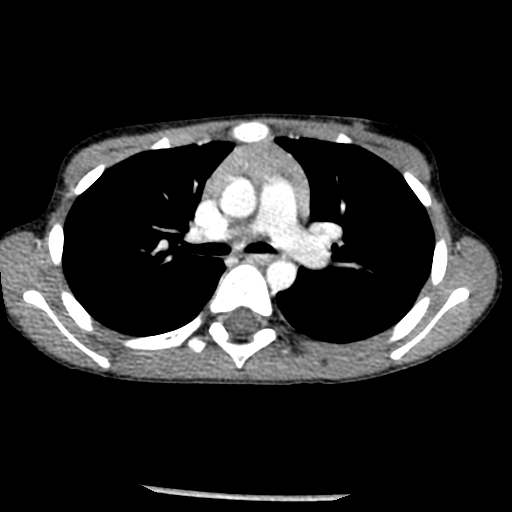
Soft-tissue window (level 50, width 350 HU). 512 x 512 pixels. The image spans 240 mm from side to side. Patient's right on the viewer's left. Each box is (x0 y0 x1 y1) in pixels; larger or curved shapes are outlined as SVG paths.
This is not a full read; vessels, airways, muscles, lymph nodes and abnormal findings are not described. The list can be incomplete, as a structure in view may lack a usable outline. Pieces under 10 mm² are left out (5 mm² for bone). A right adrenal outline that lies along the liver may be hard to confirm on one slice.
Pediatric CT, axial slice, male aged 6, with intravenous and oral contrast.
On this slice:
[{"structure": "right lung", "location": ["outline M216 141L229 142L232 148L205 180L193 216L182 233V239L188 244L216 243L221 244L225 251L219 256L224 269L212 294L191 320L169 331L132 335L104 325L76 298L64 273V224L75 201L105 171L136 154L192 144L202 146Z with a hole M162 238L168 240L169 248L153 254Z"]},
{"structure": "thymus", "location": ["outline M256 142H271L281 147L292 156L304 173L309 183L306 219H303L300 213L294 186L284 175H271L261 182H256L247 175L236 174L225 181L216 197L209 198L203 195L210 176L233 148L237 144Z"]},
{"structure": "spinal canal", "location": ["(225 307 258 340)"]},
{"structure": "esophagus", "location": ["(251 253 273 267)"]},
{"structure": "left lung", "location": ["outline M281 137L296 140L313 138L359 146L394 168L423 206L434 236L429 274L407 312L384 330L356 341H324L297 330L278 306L277 294L293 284L301 267L318 271L325 269L334 262L332 245L343 243V229L339 224L311 216L308 178L298 161L277 143Z"]},
{"structure": "bones", "location": ["outline M30 290L38 292L63 327L84 347L99 356L105 358L109 364L108 366L104 367L100 365L91 356L71 341L43 309L27 302L23 298V295L25 292Z", "(48 225 63 263)", "outline M64 292L71 295L87 313L90 319V330H86L80 327L69 314L62 299V294Z", "(74 165 103 193)", "outline M198 317L200 321L198 326L177 345L157 349H142L134 348L126 344L131 340L172 332L187 325Z", "(153 138 169 148)", "(189 339 204 351)", "outline M215 322L220 323L226 331L228 335L226 341L230 344L237 346H242L251 343L254 340V335L257 332L267 328L273 330L275 337L270 342L248 356L243 361L241 366L238 367L230 354L213 338V336L210 333L209 329L211 325Z", "(210 264 271 315)", "(234 122 267 141)", "(337 134 349 141)", "outline M460 287L465 288L468 291L467 297L463 301L457 303L446 310L420 340L399 358L394 359L391 356L392 352L405 345L418 335L443 307L451 293Z", "outline M425 297L429 299V302L424 314L419 321L404 336L395 340L391 339L394 333V329L398 323L420 300Z", "(404 172 430 205)", "(431 240 447 284)"]},
{"structure": "skin surface", "location": ["outline M246 113L365 118L398 126L420 138L435 159L441 187L451 210L489 245L499 263V294L481 323L459 343L423 363L379 377L334 384L225 385L128 381L66 367L34 347L16 329L1 303V233L27 222L45 207L67 154L82 140L111 128Z"]}]